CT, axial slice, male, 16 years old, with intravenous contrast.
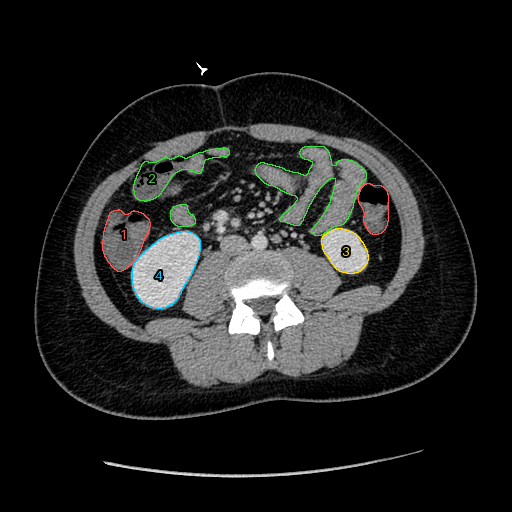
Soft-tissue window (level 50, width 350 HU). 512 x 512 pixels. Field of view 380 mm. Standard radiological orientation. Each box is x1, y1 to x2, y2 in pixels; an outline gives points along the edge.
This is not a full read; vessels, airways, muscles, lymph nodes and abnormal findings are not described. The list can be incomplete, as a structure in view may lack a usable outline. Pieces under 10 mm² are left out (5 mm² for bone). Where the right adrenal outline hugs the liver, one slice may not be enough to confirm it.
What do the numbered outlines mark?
1: large bowel
2: small bowel
3: left kidney
4: right kidney
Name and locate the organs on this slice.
- Small bowel: outline [223, 147, 229, 150, 229, 154, 226, 157, 221, 156, 206, 159, 200, 173, 196, 173, 189, 169, 182, 169, 171, 177, 161, 193, 155, 198, 144, 201, 135, 197, 133, 184, 140, 166, 144, 161, 155, 162, 166, 156, 170, 159, 178, 155, 186, 158, 198, 152]; x1=170 y1=204 x2=195 y2=226; outline [304, 146, 324, 146, 333, 165, 338, 160, 348, 159, 366, 172, 366, 178, 357, 188, 353, 207, 346, 221, 321, 235, 314, 235, 311, 229, 330, 201, 334, 178, 329, 179, 319, 189, 301, 223, 293, 225, 280, 221, 279, 218, 297, 198, 264, 183, 254, 170, 258, 163, 264, 162, 305, 175, 312, 162, 300, 156, 299, 151]
- Large bowel: x1=102 y1=209 x2=150 y2=271; x1=358 y1=183 x2=388 y2=234
- Right kidney: outline [181, 231, 191, 232, 199, 238, 200, 251, 197, 261, 179, 297, 166, 307, 151, 307, 143, 303, 134, 291, 132, 267, 138, 257, 158, 239]
- Left kidney: x1=321 y1=228 x2=368 y2=273
- Bone: outline [253, 281, 263, 281, 268, 282, 271, 286, 277, 287, 283, 285, 284, 287, 278, 293, 272, 295, 262, 294, 257, 297, 243, 298, 241, 302, 251, 309, 253, 312, 252, 315, 259, 322, 259, 331, 254, 334, 246, 332, 230, 333, 228, 330, 230, 321, 237, 303, 236, 298, 232, 292, 235, 289, 244, 288]; x1=267 y1=343 x2=273 y2=359; x1=273 y1=296 x2=303 y2=330
- Body surface (skin): outline [260, 72, 296, 74, 339, 90, 399, 137, 434, 172, 457, 210, 475, 266, 476, 307, 464, 341, 442, 367, 425, 379, 397, 391, 361, 399, 325, 402, 280, 399, 178, 419, 119, 417, 78, 401, 53, 379, 45, 367, 34, 327, 34, 300, 42, 246, 52, 215, 78, 164, 100, 131, 138, 98, 168, 86, 219, 84]